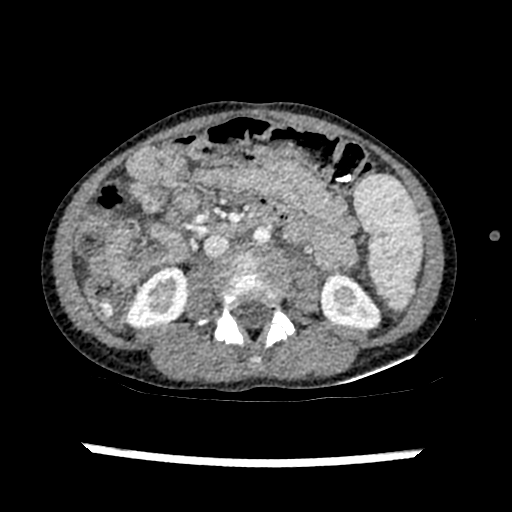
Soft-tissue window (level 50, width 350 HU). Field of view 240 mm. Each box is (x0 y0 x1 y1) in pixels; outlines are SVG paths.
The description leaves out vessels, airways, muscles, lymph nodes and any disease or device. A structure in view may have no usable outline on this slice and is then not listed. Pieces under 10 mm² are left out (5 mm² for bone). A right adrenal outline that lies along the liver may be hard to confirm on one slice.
Transverse CT slice, 6-year-old female, IV contrast given.
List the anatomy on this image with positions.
The small intestine is at outline M198 143L292 159L304 165L330 192L342 195L347 201L349 214L356 217L359 229L354 237L359 255L357 265L344 272L321 271L314 263V250L309 243H290L270 224L254 225L232 238L214 233L210 230V221L237 224L247 215L238 209L209 206L198 209L181 222L189 246V256L185 261L162 266L133 287L109 271L86 273L82 259L74 250V238L82 212L96 189L105 180L120 176L125 170V159L141 147L154 145L170 154L181 155Z. The large intestine is at outline M94 273H107L117 277L126 284L133 293L123 317L122 330L120 332L114 333L104 327L88 304L83 290V283L88 276Z; outline M236 115H251L350 138L368 150L376 170L363 176L349 194H341L327 187L316 173L293 157L205 142H197L181 153L170 152L161 146L168 138L200 130Z. Right kidney: outline M168 266L177 267L185 276L187 288L185 308L176 318L165 323L142 329L131 327L126 322V315L137 291L152 276Z. Left kidney: outline M332 274L347 276L364 290L381 313V320L376 328H359L343 325L329 320L324 315L321 306V294L326 279Z. Spleen at outline M379 173L393 176L406 189L415 206L422 232V261L415 277L412 297L402 311L389 307L373 284L369 264L370 237L360 226L354 206V193L360 181Z. Skeleton at outline M225 311H227L232 317L241 335L242 340L239 343H228L216 337L218 321Z; (237 276 254 288); outline M278 312L283 314L289 320L293 326V331L283 339H280L269 345L267 343L268 332L274 315Z. The outer skin contour is at outline M212 102H289L319 108L373 136L423 176L449 220L455 242L456 275L447 310L433 335L418 352L329 386L230 393L175 390L142 383L101 367L68 341L48 309L41 269L46 233L61 201L86 172L141 130L178 111Z.